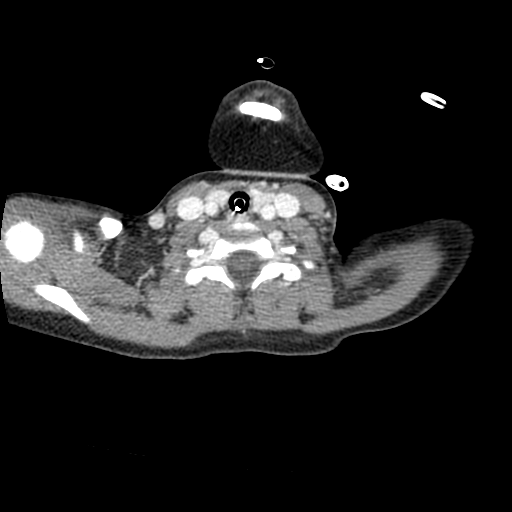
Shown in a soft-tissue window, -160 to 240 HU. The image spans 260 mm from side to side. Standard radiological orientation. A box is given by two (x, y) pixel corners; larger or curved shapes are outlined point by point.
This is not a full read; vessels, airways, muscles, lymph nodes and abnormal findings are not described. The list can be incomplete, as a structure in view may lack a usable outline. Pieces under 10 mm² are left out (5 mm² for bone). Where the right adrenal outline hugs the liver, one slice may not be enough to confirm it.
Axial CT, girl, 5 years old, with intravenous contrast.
On this slice:
Spinal canal: (228, 253)-(259, 283). Esophagus at (234, 216)-(247, 221). The skeleton is at (5, 222)-(43, 261); outline (43, 284) (60, 287) (65, 290) (76, 305) (86, 315) (87, 320) (80, 319) (63, 307) (51, 302) (39, 294) (37, 292) (37, 288) (38, 286); (75, 235)-(82, 251); (100, 217)-(121, 238); outline (206, 265) (221, 266) (224, 269) (224, 273) (232, 283) (232, 285) (230, 287) (221, 281) (211, 280) (206, 275) (203, 276) (195, 284) (187, 282) (186, 275) (190, 269) (197, 269); (187, 249)-(200, 256); outline (259, 239) (270, 243) (271, 248) (274, 252) (274, 254) (271, 257) (264, 258) (254, 250) (244, 248) (240, 248) (229, 252) (227, 255) (219, 259) (216, 259) (211, 254) (212, 245) (221, 240) (224, 240) (235, 245) (242, 243) (249, 244); (239, 101)-(281, 120); outline (271, 261) (293, 264) (300, 271) (300, 276) (297, 279) (288, 280) (284, 278) (284, 274) (281, 271) (277, 276) (260, 282) (255, 287) (253, 287) (253, 283) (260, 274) (263, 267); (283, 246)-(295, 253); (306, 263)-(310, 267). Outer skin contour: outline (256, 80) (276, 84) (291, 94) (321, 147) (323, 157) (312, 168) (311, 177) (333, 199) (333, 239) (341, 251) (348, 251) (355, 241) (367, 234) (434, 218) (455, 218) (471, 228) (475, 238) (471, 256) (434, 305) (406, 323) (355, 335) (322, 353) (274, 355) (238, 352) (193, 359) (142, 359) (120, 355) (31, 331) (10, 318) (1, 303) (0, 229) (1, 208) (13, 196) (39, 192) (85, 200) (125, 212) (147, 210) (185, 178) (216, 169) (208, 156) (208, 134) (216, 110) (227, 94).